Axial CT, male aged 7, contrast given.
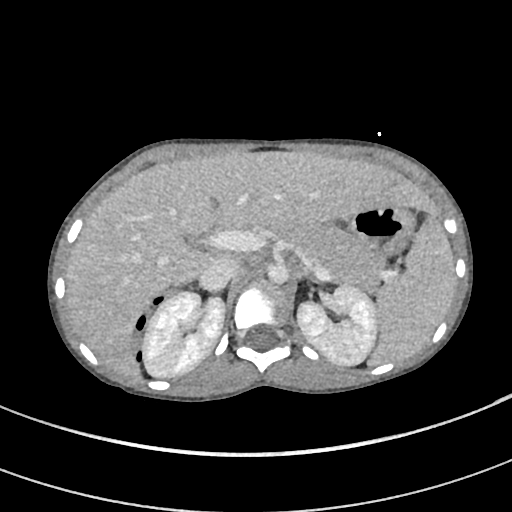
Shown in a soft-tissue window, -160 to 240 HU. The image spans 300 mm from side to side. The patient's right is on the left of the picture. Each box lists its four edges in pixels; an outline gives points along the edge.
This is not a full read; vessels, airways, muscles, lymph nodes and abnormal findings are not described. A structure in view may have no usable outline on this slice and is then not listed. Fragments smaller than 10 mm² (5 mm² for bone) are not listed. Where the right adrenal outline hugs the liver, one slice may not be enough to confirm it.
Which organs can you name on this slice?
Liver, large intestine, right kidney, spinal canal, pancreas, left kidney, left adrenal gland, stomach and spleen.
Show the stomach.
Outline (368, 207) (398, 207) (406, 209) (413, 214) (415, 218) (413, 230) (406, 244) (398, 252) (390, 255) (380, 253) (364, 244) (352, 232) (349, 225) (351, 215) (359, 209).
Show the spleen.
Outline (429, 216) (440, 223) (453, 257) (455, 284) (449, 309) (416, 352) (396, 361) (369, 366) (368, 358) (376, 349) (380, 335) (377, 293) (385, 283) (404, 273) (406, 255).
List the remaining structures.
Liver: outline (258, 152) (332, 157) (387, 168) (424, 192) (441, 216) (406, 205) (367, 205) (341, 217) (280, 230) (219, 228) (185, 235) (183, 240) (198, 250) (248, 255) (242, 263) (229, 258) (214, 261) (193, 278) (155, 293) (139, 313) (131, 331) (131, 353) (141, 376) (129, 377) (112, 369) (76, 331) (67, 300) (68, 262) (89, 216) (115, 189) (153, 166) (177, 160)
Large intestine: outline (168, 288) (178, 288) (179, 291) (164, 299) (157, 306) (149, 318) (141, 341) (141, 363) (138, 363) (134, 357) (132, 349) (132, 339) (135, 323) (150, 300) (158, 293)
Right kidney: outline (188, 291) (197, 294) (202, 304) (210, 297) (218, 297) (224, 302) (225, 315) (221, 333) (211, 352) (193, 369) (178, 376) (155, 377) (148, 373) (143, 362) (146, 330) (165, 301)
Spinal canal: outline (259, 324) (270, 326) (274, 329) (276, 333) (276, 342) (272, 347) (268, 349) (254, 349) (246, 341) (246, 334) (248, 330) (251, 327)
Pancreas: outline (312, 225) (340, 230) (387, 260) (386, 267) (379, 271) (380, 283) (373, 294) (352, 284) (336, 282) (330, 272) (292, 246) (284, 237) (283, 233) (286, 230)
Left kidney: outline (343, 285) (352, 286) (365, 293) (373, 302) (376, 313) (373, 347) (365, 359) (355, 365) (339, 365) (329, 361) (304, 335) (296, 315) (302, 302) (311, 301) (318, 304) (333, 323) (337, 324) (347, 319) (350, 316) (334, 306) (332, 297) (334, 290)
Left adrenal gland: left=309, top=275, right=323, bottom=285
Bones: left=56, top=279, right=63, bottom=296; left=68, top=220, right=81, bottom=241; left=80, top=345, right=95, bottom=362; left=150, top=382, right=168, bottom=389; left=216, top=336, right=227, bottom=354; outline (251, 289) (256, 289) (259, 291) (261, 295) (269, 302) (271, 309) (271, 320) (269, 322) (255, 323) (248, 327) (238, 327) (235, 320) (236, 306) (238, 300) (243, 293); outline (244, 347) (250, 348) (258, 353) (264, 353) (275, 348) (286, 347) (288, 348) (289, 353) (285, 357) (272, 362) (263, 370) (260, 370) (252, 361) (238, 355) (238, 349); left=303, top=347, right=317, bottom=359; left=374, top=364, right=391, bottom=373; left=434, top=325, right=445, bottom=340; left=445, top=220, right=455, bottom=232; left=456, top=260, right=464, bottom=275
Skin surface: outline (175, 138) (348, 138) (384, 144) (420, 162) (456, 201) (471, 243) (471, 293) (465, 313) (452, 336) (416, 369) (388, 381) (341, 393) (302, 393) (276, 387) (257, 387) (225, 399) (189, 403) (133, 395) (93, 375) (69, 351) (52, 318) (47, 275) (54, 240) (71, 209) (107, 171) (148, 144)